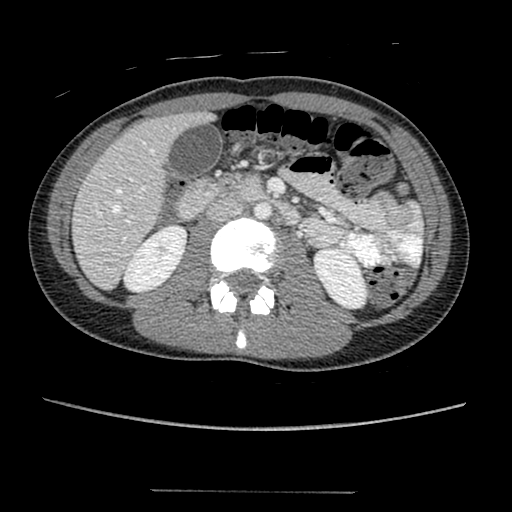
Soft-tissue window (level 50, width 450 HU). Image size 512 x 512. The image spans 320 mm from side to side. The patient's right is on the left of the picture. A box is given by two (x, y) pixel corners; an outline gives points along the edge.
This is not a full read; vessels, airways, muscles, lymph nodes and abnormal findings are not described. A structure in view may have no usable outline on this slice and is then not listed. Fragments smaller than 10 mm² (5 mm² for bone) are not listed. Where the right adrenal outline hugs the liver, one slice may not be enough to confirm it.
Axial CT, 16-year-old girl, with intravenous and oral contrast.
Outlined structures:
The liver is at outline (194, 111) (210, 111) (217, 116) (187, 125) (173, 136) (163, 160) (165, 188) (156, 219) (125, 264) (117, 285) (112, 290) (98, 287) (82, 270) (72, 237) (72, 211) (86, 174) (102, 152) (131, 127) (152, 118). Right kidney: outline (173, 225) (182, 226) (186, 231) (183, 254) (173, 272) (162, 283) (147, 291) (132, 292) (127, 289) (123, 280) (124, 272) (136, 250) (152, 234). Large intestine at outline (166, 171) (176, 178) (186, 179) (188, 181) (177, 195) (173, 205) (172, 211) (177, 221) (167, 224) (158, 229) (154, 229) (160, 215) (166, 192); outline (271, 104) (305, 110) (314, 115) (326, 114) (369, 127) (394, 155) (398, 165) (397, 178) (375, 186) (362, 197) (346, 197) (334, 181) (336, 157) (331, 151) (309, 150) (288, 156) (255, 141) (231, 138) (222, 132) (220, 118) (224, 113) (242, 107) (261, 108); (367, 264)-(416, 308). Gallbladder: (167, 124)-(221, 178). Duodenum at (175, 176)-(219, 221); outline (247, 174) (258, 175) (261, 179) (261, 185) (264, 191) (273, 198) (284, 200) (290, 203) (298, 211) (300, 219) (293, 225) (286, 225) (277, 209) (269, 201) (260, 200) (256, 202) (246, 202) (241, 199) (238, 194) (238, 188) (240, 182). The small intestine is at outline (313, 153) (326, 153) (333, 158) (331, 174) (322, 183) (322, 194) (330, 206) (338, 209) (366, 208) (371, 204) (375, 190) (385, 188) (392, 192) (399, 182) (408, 185) (408, 195) (419, 204) (423, 215) (424, 239) (419, 265) (376, 262) (364, 266) (343, 247) (314, 247) (307, 241) (300, 229) (301, 222) (307, 217) (336, 224) (349, 233) (364, 231) (280, 176) (278, 170) (281, 166). Left kidney at (314, 248)-(366, 309). Bones: outline (240, 218) (254, 220) (271, 234) (274, 245) (274, 249) (268, 257) (271, 266) (264, 271) (255, 271) (249, 267) (243, 267) (224, 272) (217, 269) (212, 262) (210, 249) (214, 236) (227, 223); (210, 281)-(236, 312); (236, 332)-(245, 347); (250, 286)-(273, 314). The skin surface is at outline (207, 76) (304, 76) (338, 82) (394, 108) (427, 139) (451, 176) (463, 204) (469, 232) (469, 256) (455, 301) (425, 336) (406, 349) (373, 363) (330, 371) (287, 371) (242, 361) (188, 361) (137, 353) (84, 333) (54, 308) (38, 283) (28, 247) (32, 203) (49, 167) (78, 133) (109, 110) (161, 86).